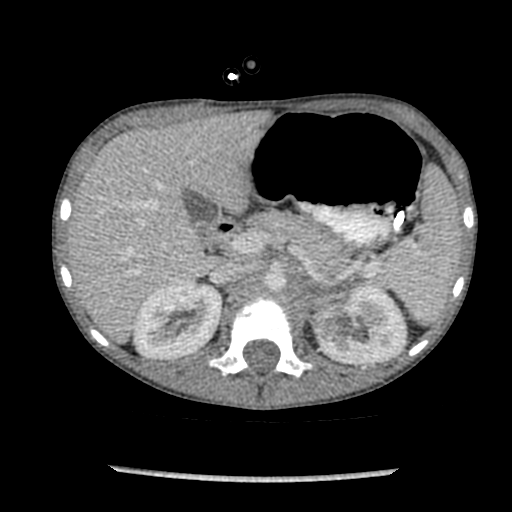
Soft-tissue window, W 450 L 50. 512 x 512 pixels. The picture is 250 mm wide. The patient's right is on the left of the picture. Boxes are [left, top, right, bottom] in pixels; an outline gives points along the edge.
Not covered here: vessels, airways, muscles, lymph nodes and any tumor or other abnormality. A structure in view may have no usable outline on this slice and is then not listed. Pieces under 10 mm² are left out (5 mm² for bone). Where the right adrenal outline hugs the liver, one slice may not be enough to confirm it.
Axial CT image, boy, 6 years old, with intravenous and oral contrast.
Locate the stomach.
Outline 287,111 326,114 374,112 401,125 424,152 414,219 398,233 360,250 306,215 259,201 248,178 250,157 266,125.
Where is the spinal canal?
Outline 259,339 271,341 279,349 279,359 276,365 268,371 253,370 245,361 243,356 243,350 246,344 250,341.
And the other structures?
- Liver: outline 254,111 269,112 269,115 247,155 244,173 247,198 240,210 223,208 190,182 182,181 177,186 190,231 215,261 195,276 165,281 151,289 135,311 128,338 124,342 111,339 86,310 70,266 69,224 75,192 82,176 107,143 129,130
- Gallbladder: outline 182,184 191,187 216,205 216,216 214,219 206,225 199,228 195,233 193,232 190,226 184,207 181,194
- Spleen: outline 430,162 441,170 455,192 462,237 445,307 432,325 424,326 382,282 381,273 391,252 409,239 422,222 424,175
- Pancreas: outline 272,211 288,212 314,224 345,244 354,252 354,255 336,271 325,269 290,236 277,231 259,229 250,221 250,218 253,216
- Duodenum: outline 222,217 229,217 237,220 242,225 242,230 234,240 226,245 215,245 208,240 206,234 210,225
- Right kidney: outline 176,282 211,286 221,302 219,319 210,337 199,348 173,359 147,359 139,354 134,344 138,315 155,291
- Left kidney: outline 351,284 382,292 401,315 408,337 405,348 394,360 348,364 330,357 320,347 312,326 312,313 324,300 337,297
- Bones: [60, 200, 70, 219]; [61, 267, 71, 286]; [91, 330, 108, 345]; outline 260,299 271,300 282,309 288,323 294,354 300,361 311,365 310,368 305,368 299,376 276,369 280,358 280,349 276,343 267,338 253,339 245,344 242,357 247,365 239,371 228,372 224,375 218,367 210,365 211,360 220,358 229,349 236,318 242,315 246,306 250,306; [409, 340, 427, 355]; [453, 277, 463, 296]; [463, 207, 473, 227]
- Skin surface: outline 322,94 375,94 412,106 447,137 467,167 477,211 475,257 463,302 439,342 408,371 372,391 334,403 270,411 234,409 177,397 133,377 101,355 88,342 68,311 52,265 54,202 64,171 80,143 109,116 144,102 174,98 290,101